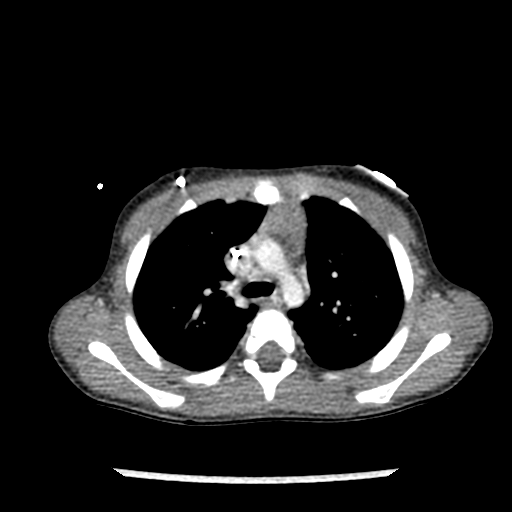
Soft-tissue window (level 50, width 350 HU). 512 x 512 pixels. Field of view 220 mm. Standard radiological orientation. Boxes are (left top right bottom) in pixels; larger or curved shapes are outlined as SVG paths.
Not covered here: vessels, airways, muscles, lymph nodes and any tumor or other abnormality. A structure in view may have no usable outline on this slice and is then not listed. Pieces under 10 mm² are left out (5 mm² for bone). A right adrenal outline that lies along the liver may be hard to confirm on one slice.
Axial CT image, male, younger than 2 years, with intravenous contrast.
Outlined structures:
Spinal canal: outline M269 343H276L281 350L282 361L280 365L276 368H263L258 362V353L261 347Z
Right lung: outline M217 200L227 205L238 202L256 204L263 210L252 233L224 253L222 261L229 277L221 280L218 288L236 307L247 310L252 306L254 311L226 358L210 367L191 369L167 359L153 346L138 321L134 294L148 251L158 237L180 216Z
Left lung: outline M316 197L329 200L358 216L391 255L399 280L402 304L393 331L377 351L354 365L329 367L316 361L308 352L291 316V312L302 307L312 294L308 276L307 203Z
Thymus: outline M276 203H290L301 206L306 220L303 249L301 253L297 251L293 242L283 233L277 231L259 230L260 225L270 208Z
Esophagus: (258 297 283 306)
Skeleton: outline M93 341H98L105 344L112 351L125 370L141 382L154 389L177 396H181L183 398V401L176 406H160L154 401L148 393L122 373L119 369L92 354L88 346Z; outline M146 235L149 236V239L145 255L131 290L129 291L126 285L127 264L132 251L138 242Z; outline M128 315L133 319L141 333L158 356L160 362L159 367H156L147 362L134 347L126 326V317Z; (180 200 195 212); (186 366 224 385); outline M287 358L293 360L296 363L295 367L291 372L277 383L275 386L273 397L270 400H268L265 396L261 384L245 368L244 361L247 359H252L258 365V369L261 372L274 373L278 372L281 369L282 363Z; outline M266 310H275L281 313L287 320L294 342L292 351L287 352L273 339H269L264 342L253 353H250L246 349V343L255 319L260 313Z; (254 181 279 203); (340 199 359 213); outline M439 333H446L450 338L449 343L444 348L425 359L411 372L399 384L386 402H360L356 398V396L360 392L388 384L403 375L416 362L431 339Z; outline M404 327L407 329V336L397 355L383 369L378 371H371L370 369L374 358Z; outline M390 235H392L400 243L410 263L413 276V285L411 295L408 299L406 298L404 288L394 259V255L390 246Z
Outer skin contour: outline M314 164L362 166L394 182L414 206L439 268L478 297L486 307L491 321L489 340L473 366L453 387L421 405L369 419L196 425L159 421L107 407L85 395L69 380L52 353L49 340L52 321L67 301L97 277L106 260L118 217L140 190L164 174L186 167L271 168Z